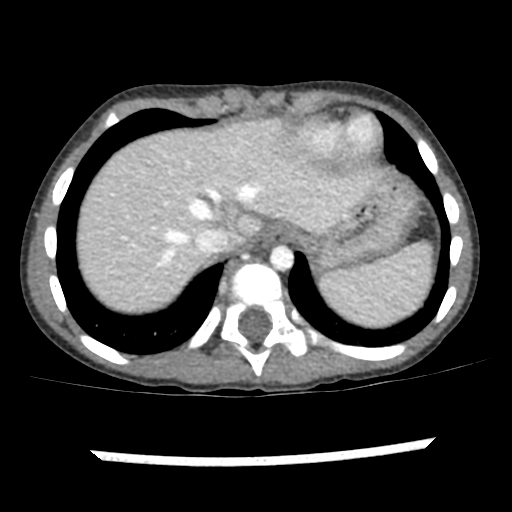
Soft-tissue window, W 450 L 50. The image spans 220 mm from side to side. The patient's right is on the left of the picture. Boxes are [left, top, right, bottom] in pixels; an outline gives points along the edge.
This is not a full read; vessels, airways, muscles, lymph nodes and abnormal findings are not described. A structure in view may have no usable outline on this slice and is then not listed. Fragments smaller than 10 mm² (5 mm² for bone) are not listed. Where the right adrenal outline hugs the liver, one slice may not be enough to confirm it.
Axial CT image, girl aged 3, contrast-enhanced.
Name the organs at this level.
Right lung, liver, vertebral canal, esophagus, heart, left lung, stomach and spleen.
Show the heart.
Outline 342,107 365,110 380,124 383,147 375,159 344,173 318,173 298,167 283,155 281,138 293,122 307,114.
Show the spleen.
Outline 420,240 426,240 431,245 429,280 420,303 403,317 382,326 360,324 341,315 324,297 320,278 325,272 375,261.
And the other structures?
- Right lung: outline 143,110 167,110 199,123 164,127 138,135 114,149 97,168 83,190 75,217 73,254 79,279 91,299 106,312 122,318 149,318 173,308 201,274 215,266 220,266 221,270 207,314 188,337 166,349 138,352 113,347 91,335 78,322 68,306 60,282 56,255 60,207 80,163 107,130
- Liver: outline 263,118 279,118 287,122 279,138 279,153 298,169 331,176 375,165 385,175 338,221 321,233 269,213 251,210 249,213 263,222 261,228 235,248 206,258 177,294 162,305 143,311 125,311 102,301 88,285 80,267 78,228 88,191 108,161 130,144 155,134 209,132
- Vertebral canal: outline 250,309 259,309 265,312 269,317 269,331 264,337 260,339 246,338 241,334 238,328 238,322 240,317 243,313
- Esophagus: [263, 226, 294, 244]
- Left lung: outline 298,254 301,254 305,259 311,284 323,305 340,322 360,330 362,332 360,335 351,332 346,339 335,339 321,331 301,313 292,300 289,287 290,273 296,263; outline 379,114 390,118 415,145 419,157 433,177 441,197 449,235 447,283 439,306 420,329 403,338 399,337 401,331 397,328 424,309 437,281 442,254 442,222 424,188 409,173 403,171 387,157 386,136
- Stomach: outline 388,177 403,182 417,199 414,219 403,240 397,246 371,257 321,268 319,258 324,235 378,181
- Bone: [44, 227, 56, 257]; [49, 276, 65, 311]; [52, 168, 73, 204]; outline 82,336 92,338 113,349 127,362 122,364 115,363 94,353 84,345 81,340; [190, 307, 220, 347]; outline 246,264 266,266 277,275 281,290 279,299 284,306 285,316 297,330 303,333 306,346 305,352 297,356 282,342 266,346 264,340 273,325 271,315 262,305 256,303 247,305 240,312 237,320 238,331 247,341 244,347 252,354 269,350 259,375 237,347 239,344 226,340 221,335 228,308 241,301 234,294 233,279; outline 331,343 366,348 381,348 400,345 404,348 401,353 391,358 383,360 366,360 342,353 336,350; [418, 140, 437, 173]; [436, 287, 456, 321]; [444, 193, 459, 223]; [450, 236, 462, 265]
- Body surface (skin): outline 318,80 367,84 404,102 440,144 469,199 478,237 475,288 461,318 426,356 407,369 387,376 334,383 299,393 221,391 197,394 139,385 106,375 65,352 40,329 27,307 21,286 20,256 26,222 53,162 96,110 122,92 149,85 273,85